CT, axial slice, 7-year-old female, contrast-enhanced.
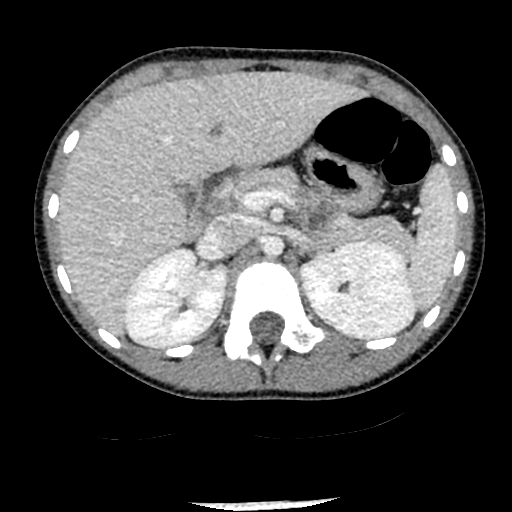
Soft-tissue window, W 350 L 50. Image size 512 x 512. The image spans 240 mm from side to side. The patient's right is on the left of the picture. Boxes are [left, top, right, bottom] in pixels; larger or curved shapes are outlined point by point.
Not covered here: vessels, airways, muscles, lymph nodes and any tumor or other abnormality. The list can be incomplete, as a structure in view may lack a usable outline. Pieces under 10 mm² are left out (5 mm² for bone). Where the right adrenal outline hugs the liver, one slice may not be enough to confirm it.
On this slice:
[{"structure": "liver", "location": ["outline 240,71 292,72 349,84 369,93 328,109 315,122 307,140 283,157 266,162 227,162 205,172 198,182 178,181 174,188 175,200 186,214 181,243 155,255 135,273 123,298 125,335 115,337 100,326 82,304 68,277 62,256 60,196 76,146 98,113 129,91 173,80"]},
{"structure": "right kidney", "location": ["outline 179,248 188,249 197,256 196,265 200,270 208,271 217,264 225,268 226,285 221,309 201,335 186,343 159,348 140,345 129,336 125,324 125,303 130,286 149,262"]},
{"structure": "gallbladder", "location": ["outline 181,182 191,182 197,188 197,199 195,205 190,211 185,211 181,207 177,198 177,189"]},
{"structure": "duodenum", "location": ["outline 234,163 247,164 254,167 234,179 225,209 215,215 195,239 187,243 185,242 184,237 188,220 198,202 202,179 208,172"]},
{"structure": "pancreas", "location": ["outline 280,165 290,165 295,170 299,179 299,191 296,196 278,190 252,190 245,194 243,206 248,210 261,211 263,213 261,216 248,213 229,213 226,211 232,188 240,176 257,168", "outline 386,214 391,214 396,217 415,240 408,261 391,245 374,237 366,237 334,245 330,243 330,227 336,216 351,215 358,219 364,219"]},
{"structure": "spinal canal", "location": ["outline 265,310 271,310 279,313 284,320 284,327 280,337 272,343 263,343 256,340 250,332 249,328 249,322 251,317 256,313"]},
{"structure": "small intestine", "location": ["outline 303,184 312,188 342,211 342,213 334,215 331,219 325,243 313,241 307,238 290,217 290,213 298,202"]},
{"structure": "left kidney", "location": ["outline 361,240 381,242 400,255 415,306 414,316 407,327 369,340 344,335 317,315 308,302 299,276 299,269 305,261 333,247"]},
{"structure": "stomach", "location": ["outline 310,145 354,162 373,173 382,189 382,199 378,205 368,213 354,215 318,191 307,180 304,173 304,155 306,148"]},
{"structure": "large intestine", "location": ["outline 367,96 375,96 393,105 428,132 433,159 419,183 394,187 373,166 330,151 311,139 316,125 327,113"]},
{"structure": "spleen", "location": ["outline 436,163 445,167 451,182 457,237 451,269 439,296 429,307 419,309 410,281 409,268 417,241 420,191"]},
{"structure": "bones", "location": ["[47, 194, 58, 217]", "[57, 265, 71, 292]", "[63, 131, 78, 153]", "[98, 328, 120, 347]", "[166, 345, 192, 356]", "outline 262,262 279,264 289,272 296,283 305,316 315,328 322,331 323,337 309,350 296,351 281,341 284,318 272,310 259,311 249,321 252,338 247,347 249,356 259,356 258,364 239,356 232,359 228,356 224,343 238,278 245,269", "[367, 337, 395, 349]", "[423, 306, 439, 327]", "[442, 145, 455, 165]", "[453, 251, 464, 275]", "[456, 192, 467, 212]"]},
{"structure": "skin surface", "location": ["outline 181,46 324,49 359,54 384,64 407,79 458,136 481,187 485,216 483,260 477,283 460,318 445,338 414,366 373,389 335,399 195,399 157,389 122,371 87,345 65,320 44,281 34,238 34,200 46,153 69,115 110,74 144,54"]}]